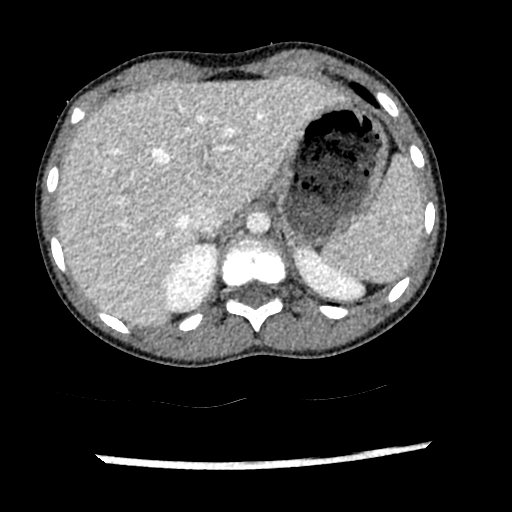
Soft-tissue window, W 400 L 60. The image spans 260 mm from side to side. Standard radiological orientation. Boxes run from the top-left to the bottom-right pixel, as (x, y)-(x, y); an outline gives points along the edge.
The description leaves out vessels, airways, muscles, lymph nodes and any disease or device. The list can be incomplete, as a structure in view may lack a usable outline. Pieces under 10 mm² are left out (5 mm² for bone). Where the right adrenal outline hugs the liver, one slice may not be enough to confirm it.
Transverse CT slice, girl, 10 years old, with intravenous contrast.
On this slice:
| Organ or tissue | Where |
|---|---|
| Liver | outline (286, 76) (318, 82) (344, 96) (346, 103) (322, 109) (303, 124) (267, 187) (241, 210) (224, 217) (215, 207) (207, 205) (195, 214) (193, 225) (200, 238) (185, 246) (163, 275) (161, 300) (169, 316) (167, 323) (140, 327) (100, 310) (78, 284) (66, 258) (58, 227) (61, 169) (67, 149) (83, 122) (112, 100) (161, 84) (263, 80); 101.5 cm² |
| Right kidney | outline (203, 242) (213, 243) (217, 251) (217, 272) (213, 285) (204, 299) (193, 309) (184, 312) (171, 311) (166, 307) (163, 297) (163, 282) (166, 274) (176, 258) (185, 249) (195, 243); 7.4 cm² |
| Spinal canal | (242, 284)-(264, 305) |
| Stomach | outline (350, 105) (372, 115) (384, 131) (386, 155) (383, 173) (370, 202) (351, 224) (327, 241) (309, 245) (291, 232) (278, 210) (284, 163) (295, 139) (313, 116); 28.7 cm² |
| Left adrenal gland | (282, 225)-(295, 249) |
| Left kidney | outline (306, 246) (311, 248) (323, 260) (336, 269) (359, 280) (365, 287) (365, 293) (359, 298) (344, 301) (330, 299) (315, 292) (302, 278) (294, 259) (295, 250); 5.5 cm² |
| Spleen | outline (394, 153) (400, 153) (407, 159) (419, 185) (423, 202) (423, 231) (408, 268) (394, 280) (375, 283) (336, 267) (322, 257) (320, 251) (365, 214); 19.0 cm² |
| Left lung | (355, 85)-(372, 102) |
| Bones | (47, 168)-(58, 191); (51, 238)-(64, 270); (72, 108)-(83, 122); (100, 313)-(127, 333); (180, 314)-(201, 330); (222, 238)-(284, 285); outline (276, 299) (281, 303) (281, 309) (266, 317) (257, 330) (252, 326) (250, 321) (245, 316) (231, 313) (226, 308) (227, 303) (231, 300) (249, 306) (253, 309) (257, 309); (320, 306)-(346, 318); (378, 93)-(397, 116); (388, 278)-(409, 301); (410, 146)-(423, 167); (425, 203)-(434, 232) |
| Skin surface | outline (278, 42) (320, 44) (361, 60) (396, 88) (416, 116) (435, 154) (445, 200) (443, 248) (427, 289) (415, 306) (383, 333) (357, 347) (325, 357) (258, 355) (208, 366) (182, 367) (143, 359) (110, 345) (87, 329) (65, 305) (50, 279) (38, 241) (36, 181) (44, 150) (62, 110) (89, 82) (137, 56) (173, 50) (236, 52) |